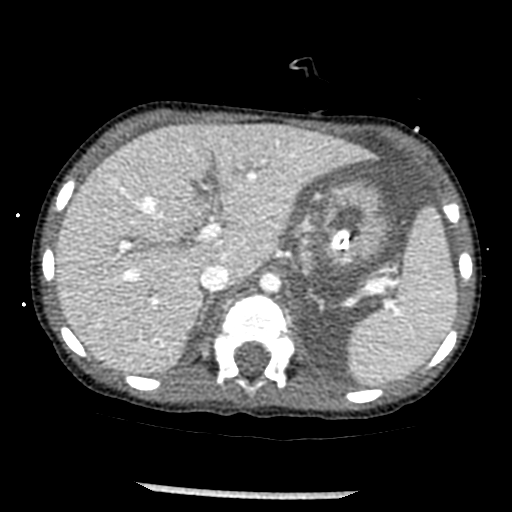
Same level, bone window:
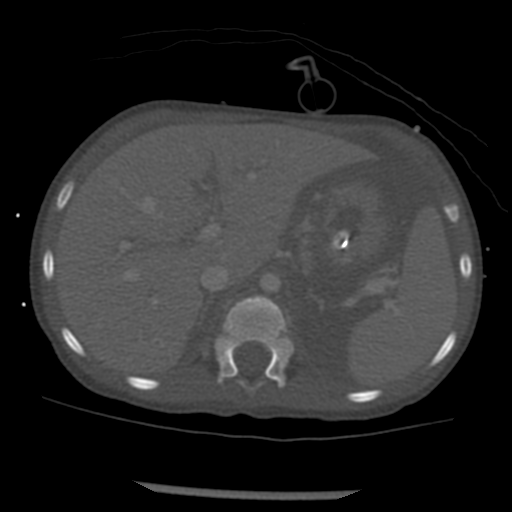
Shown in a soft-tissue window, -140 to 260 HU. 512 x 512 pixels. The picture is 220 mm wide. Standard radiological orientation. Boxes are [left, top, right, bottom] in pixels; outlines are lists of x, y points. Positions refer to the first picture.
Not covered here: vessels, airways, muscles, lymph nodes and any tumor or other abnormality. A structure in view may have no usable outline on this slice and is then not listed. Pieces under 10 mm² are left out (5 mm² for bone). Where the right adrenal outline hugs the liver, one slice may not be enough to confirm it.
Axial CT image, boy aged 3, contrast-enhanced.
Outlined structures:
| Label | Position |
|---|---|
| Vertebral canal | outline 250,344 260,346 265,350 267,354 266,364 261,369 256,371 246,371 242,369 237,364 236,361 236,353 238,350 241,347 |
| Liver | outline 247,123 281,124 313,130 357,145 377,158 341,165 306,183 297,193 273,250 247,275 232,281 226,268 220,264 208,265 200,271 197,281 202,292 201,303 181,354 172,366 142,373 104,363 72,329 56,285 56,245 74,196 103,160 143,134 173,126 |
| Spleen | outline 427,204 432,204 439,214 453,267 457,291 453,322 432,355 411,373 386,384 361,382 352,376 347,364 350,334 361,320 386,308 396,297 410,229 419,211 |
| Stomach | outline 351,178 370,182 381,192 389,212 390,235 382,252 369,263 354,269 337,269 331,267 324,256 324,205 332,187 |
| Pancreas | outline 294,228 300,229 307,235 313,249 314,266 311,272 306,275 302,272 299,263 298,242 290,233 290,231; [358, 271, 377, 282] |
| Right adrenal | outline 208,296 212,296 212,300 206,310 201,324 197,329 200,314 |
| Bone | [42, 249, 54, 279]; [56, 181, 73, 210]; [61, 327, 85, 356]; [126, 376, 159, 390]; outline 256,295 270,299 279,307 286,322 286,335 293,345 293,351 282,371 285,377 285,384 282,387 265,375 264,371 271,359 271,352 256,340 244,341 234,349 233,360 238,369 237,374 225,377 220,383 217,381 220,364 214,345 216,339 224,333 222,326 226,315 236,302; [240, 380, 261, 394]; [347, 389, 381, 402]; [429, 331, 456, 366]; [443, 204, 459, 222]; [459, 253, 472, 279] |
| Body surface (skin) | outline 155,101 380,116 407,124 426,136 443,154 461,185 473,216 481,254 481,294 475,324 465,348 446,375 422,397 396,411 353,420 169,413 102,395 79,381 56,353 32,302 30,258 36,221 52,182 78,147 121,112 |